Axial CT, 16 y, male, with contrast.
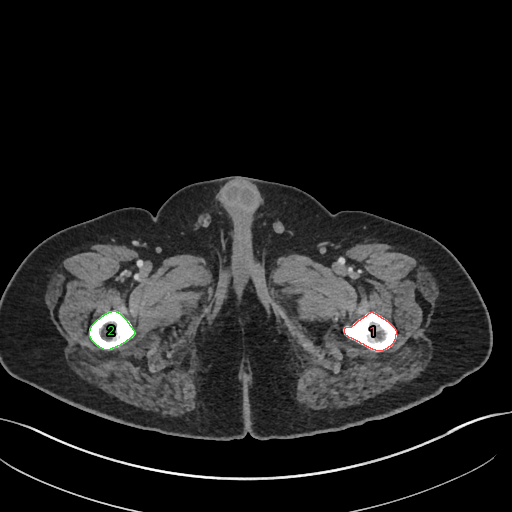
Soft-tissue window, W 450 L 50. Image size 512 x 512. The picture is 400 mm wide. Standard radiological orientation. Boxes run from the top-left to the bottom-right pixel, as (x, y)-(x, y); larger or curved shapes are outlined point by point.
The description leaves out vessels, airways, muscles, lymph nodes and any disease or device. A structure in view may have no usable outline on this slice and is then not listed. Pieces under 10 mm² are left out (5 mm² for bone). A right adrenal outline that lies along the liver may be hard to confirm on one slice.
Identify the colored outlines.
1: left proximal femur
2: right proximal femur
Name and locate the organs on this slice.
Right proximal femur: outline (111, 311) (116, 311) (120, 313) (132, 327) (134, 330) (134, 334) (120, 345) (110, 349) (103, 349) (91, 340) (89, 336) (89, 330) (91, 325) (97, 319)
Left proximal femur: outline (370, 312) (373, 312) (388, 321) (396, 330) (393, 343) (383, 350) (372, 349) (348, 337) (344, 333) (345, 327) (350, 327)
Outer skin contour: outline (231, 176) (291, 186) (332, 212) (353, 210) (372, 214) (422, 232) (442, 244) (465, 269) (487, 309) (492, 341) (485, 362) (431, 399) (392, 417) (295, 439) (240, 437) (228, 441) (174, 437) (121, 425) (60, 401) (13, 377) (1, 367) (1, 292) (39, 244) (57, 232) (116, 210) (138, 208) (153, 212) (186, 186)